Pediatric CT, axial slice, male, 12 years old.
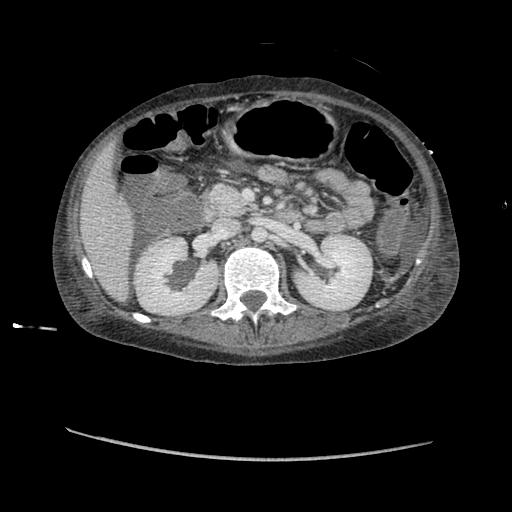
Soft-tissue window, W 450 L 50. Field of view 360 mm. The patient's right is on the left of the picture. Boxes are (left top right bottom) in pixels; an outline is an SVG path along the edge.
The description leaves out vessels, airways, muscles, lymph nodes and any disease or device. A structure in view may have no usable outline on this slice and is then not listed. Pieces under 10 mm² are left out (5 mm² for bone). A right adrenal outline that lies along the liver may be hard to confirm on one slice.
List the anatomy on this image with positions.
Liver: outline M113 138L116 140L112 174L133 218V238L127 268L130 295L125 302L112 299L97 280L88 260L79 223L80 203L88 172L102 148Z. Large intestine at outline M198 101L221 107L219 123L207 135L206 146L199 150L190 147L180 153L160 151L157 157L187 176V185L199 200L204 225L192 232L148 233L141 227L142 214L133 210L122 192L120 133L143 116Z; outline M357 118L381 125L398 143L415 170V177L408 191L409 208L403 235L393 259L380 257L376 248V231L386 204L385 197L341 156L344 133Z. The right kidney is at outline M172 235L185 239L188 255L174 267L170 277L171 285L177 289L184 287L200 263L205 260L217 263L218 281L212 295L194 311L164 316L150 313L138 304L132 273L139 254L149 243L160 237Z. Duodenum at outline M203 196L210 200L215 206L216 217L212 221H208L204 216L202 207Z. Pancreas: outline M215 183L226 184L234 188L251 206V208L246 213L241 215L228 216L220 214L218 211L217 204L207 194L208 189Z. The stomach is at outline M276 97L306 100L334 116L338 131L327 156L312 162L247 158L234 154L226 147L223 130L227 120L254 102Z. Spinal canal at outline M250 290L261 291L266 295L265 301L257 308H250L244 305L241 301L242 293Z. Small intestine at outline M262 164H271L287 171L289 173V179L282 185L269 183L259 179L257 177V171Z; outline M328 167L341 170L351 180L360 179L368 184L374 206V215L369 223L350 230L316 234L307 231L299 221L284 222L274 218L276 211L284 209L296 210L311 219H321L332 212L343 209L346 204L344 198L314 177L317 170Z. Left kidney at outline M337 234L356 237L366 245L371 254L373 271L366 292L353 307L331 311L307 302L294 284L292 273L297 269L309 268L321 279L326 280L333 271L323 266L321 262L320 243L325 237Z. Bones: (82 258 92 277); (133 313 149 322); outline M248 247L267 252L275 261L278 271L277 290L286 302L295 305L294 310L284 314L279 311L274 313L262 309L261 307L267 299L266 294L259 289H248L239 297L245 306L239 319L232 317L222 319L212 315V311L222 306L228 297L224 283V267L228 258L237 250Z. Skin surface at outline M258 74L318 78L353 90L392 113L424 144L443 180L457 240L459 273L449 303L431 325L399 343L364 353L303 363H207L117 343L90 333L74 320L64 305L52 265V240L58 207L77 160L105 128L159 94L189 84Z.